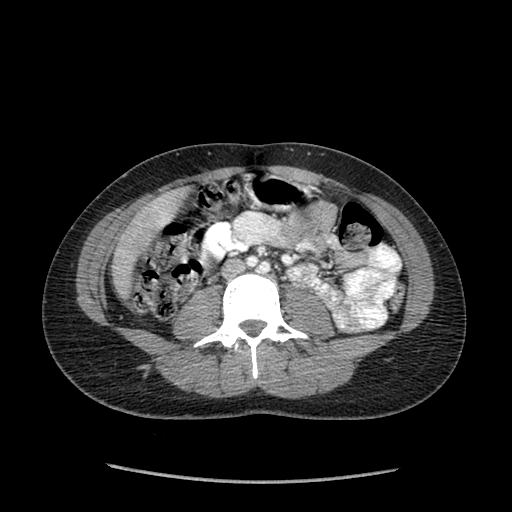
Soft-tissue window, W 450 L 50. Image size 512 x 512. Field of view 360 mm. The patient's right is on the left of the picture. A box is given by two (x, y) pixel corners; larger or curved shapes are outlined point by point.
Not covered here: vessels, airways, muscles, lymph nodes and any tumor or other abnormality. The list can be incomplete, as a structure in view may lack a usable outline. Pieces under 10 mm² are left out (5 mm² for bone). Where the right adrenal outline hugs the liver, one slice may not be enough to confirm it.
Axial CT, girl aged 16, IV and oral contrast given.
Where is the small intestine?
Outline (316, 201) (326, 201) (336, 207) (330, 232) (345, 253) (362, 253) (385, 244) (398, 254) (401, 269) (395, 279) (395, 287) (384, 301) (388, 317) (381, 326) (358, 333) (340, 330) (325, 303) (314, 292) (289, 279) (288, 268) (300, 262) (311, 262) (318, 268) (317, 275) (342, 293) (342, 274) (346, 270) (335, 263) (335, 253) (329, 248) (317, 256) (261, 243) (244, 251) (229, 251) (216, 267) (205, 265) (202, 240) (213, 224) (231, 222) (248, 210) (281, 219).
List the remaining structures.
Liver: outline (183, 186) (191, 186) (187, 195) (171, 218) (136, 258) (132, 269) (129, 293) (124, 299) (116, 289) (112, 271) (114, 252) (122, 234) (133, 216) (148, 202) (164, 192)
Large intestine: outline (243, 173) (254, 175) (246, 186) (247, 198) (254, 205) (233, 217) (215, 221) (204, 230) (199, 248) (205, 270) (201, 285) (169, 319) (158, 320) (137, 313) (130, 302) (136, 267) (194, 187) (206, 180); (334, 195)-(385, 251); outline (400, 281) (405, 284) (405, 293) (401, 305) (398, 310) (394, 312) (391, 310) (388, 302)
Stomach: (247, 175)-(311, 211)
Skeleton: outline (243, 275) (256, 275) (273, 281) (277, 287) (283, 320) (305, 335) (305, 337) (291, 337) (284, 341) (262, 338) (255, 349) (257, 362) (255, 377) (252, 374) (250, 347) (244, 339) (239, 338) (236, 347) (226, 346) (219, 340) (196, 345) (222, 324) (226, 288) (232, 280) with a hole (247, 319) (259, 319) (266, 325) (257, 336) (250, 337) (239, 326)
Outer skin contour: outline (220, 142) (301, 142) (345, 152) (388, 175) (425, 211) (453, 257) (465, 302) (465, 336) (459, 359) (433, 394) (403, 411) (369, 419) (305, 419) (268, 413) (213, 419) (155, 419) (124, 413) (95, 401) (61, 371) (44, 336) (42, 299) (48, 270) (70, 227) (109, 184) (144, 160) (176, 148)